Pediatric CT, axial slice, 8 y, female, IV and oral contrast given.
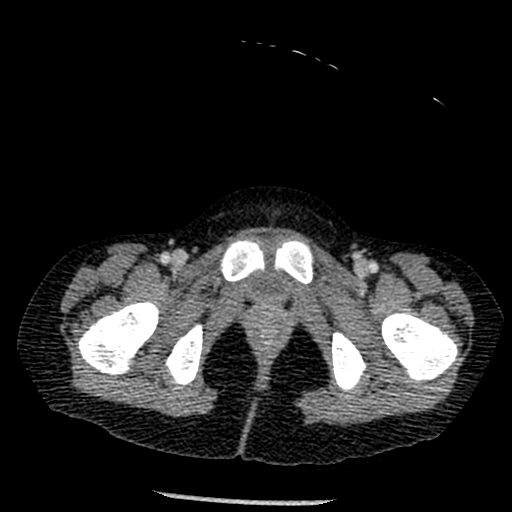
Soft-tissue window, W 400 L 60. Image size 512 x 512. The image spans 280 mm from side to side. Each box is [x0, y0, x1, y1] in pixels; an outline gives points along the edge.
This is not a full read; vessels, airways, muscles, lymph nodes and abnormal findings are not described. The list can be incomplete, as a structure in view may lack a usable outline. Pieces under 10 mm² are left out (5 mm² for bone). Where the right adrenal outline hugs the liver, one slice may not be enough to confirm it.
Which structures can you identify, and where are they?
Bladder: [245, 270, 288, 310]; area 4.3 cm²
Upper right femur: outline 138,303 149,303 155,306 157,322 154,329 131,360 128,371 107,374 98,370 82,355 79,348 81,339 107,315; area 10.9 cm²
Upper left femur: outline 395,314 406,314 417,318 442,331 453,343 455,355 437,377 421,381 415,380 392,353 382,336 382,325 386,318; area 10.0 cm²
Remaining bones: [166, 326, 202, 384]; [222, 241, 263, 281]; [275, 241, 312, 283]; [332, 333, 365, 390]
Body surface (skin): outline 255,186 288,187 311,194 356,230 378,238 445,251 467,263 484,281 501,314 497,338 473,390 438,434 415,445 330,465 278,466 239,459 195,459 127,443 91,424 56,411 44,399 21,356 18,332 30,298 51,267 69,251 88,242 177,228 227,194